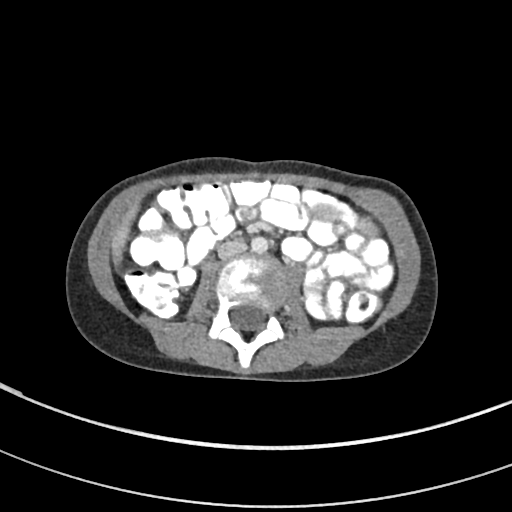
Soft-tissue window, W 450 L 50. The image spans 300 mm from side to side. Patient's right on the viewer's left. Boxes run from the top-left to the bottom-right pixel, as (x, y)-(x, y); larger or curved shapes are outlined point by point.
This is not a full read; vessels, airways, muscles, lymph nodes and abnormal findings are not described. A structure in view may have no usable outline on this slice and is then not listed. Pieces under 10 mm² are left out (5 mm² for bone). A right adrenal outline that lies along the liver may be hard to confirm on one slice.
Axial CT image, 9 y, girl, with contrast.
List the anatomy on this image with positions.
- Liver: outline (141, 195) (143, 195) (139, 202) (136, 216) (128, 232) (118, 268) (117, 270) (115, 270) (111, 255) (111, 245) (114, 233) (118, 223) (128, 207) (136, 198)
- Small intestine: outline (326, 193) (377, 223) (395, 268) (392, 283) (384, 293) (361, 287) (352, 289) (345, 299) (342, 320) (318, 321) (308, 313) (302, 293) (305, 267) (280, 250) (283, 238) (296, 234) (295, 231) (254, 220) (236, 227) (196, 266) (187, 260) (186, 243) (190, 232) (239, 206) (254, 206) (266, 199) (310, 206) (319, 202)
- Large intestine: outline (240, 179) (268, 179) (319, 189) (322, 197) (311, 204) (267, 197) (252, 205) (237, 205) (216, 219) (194, 227) (187, 236) (184, 251) (185, 259) (195, 269) (197, 277) (183, 309) (171, 319) (162, 319) (143, 308) (126, 287) (124, 267) (136, 224) (157, 191) (184, 182); (345, 289)-(383, 324)
- Skeleton: outline (232, 261) (248, 270) (260, 270) (260, 272) (257, 275) (249, 273) (242, 281) (245, 284) (249, 283) (257, 286) (256, 295) (249, 297) (246, 293) (237, 293) (228, 298) (231, 302) (240, 301) (230, 306) (227, 310) (230, 327) (245, 343) (250, 343) (267, 328) (267, 323) (273, 317) (277, 320) (283, 333) (281, 338) (279, 337) (261, 345) (252, 354) (247, 367) (242, 366) (238, 351) (229, 342) (209, 335) (220, 305) (217, 290) (221, 273) (226, 265)
- Outer skin contour: outline (207, 156) (312, 162) (382, 178) (398, 186) (410, 198) (423, 221) (437, 272) (433, 320) (416, 351) (390, 369) (361, 377) (263, 381) (197, 377) (144, 369) (110, 357) (93, 346) (74, 323) (66, 297) (68, 255) (83, 219) (95, 202) (120, 181) (164, 164)